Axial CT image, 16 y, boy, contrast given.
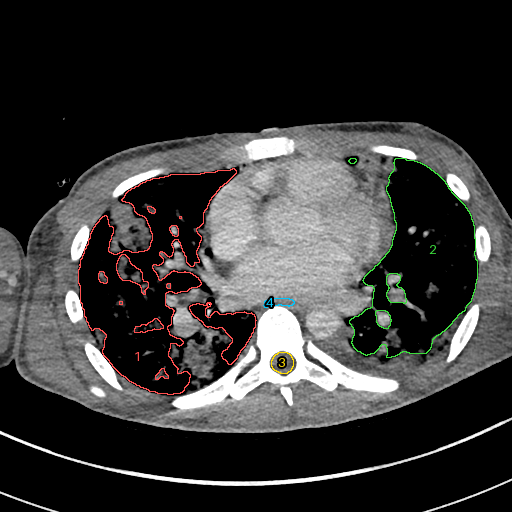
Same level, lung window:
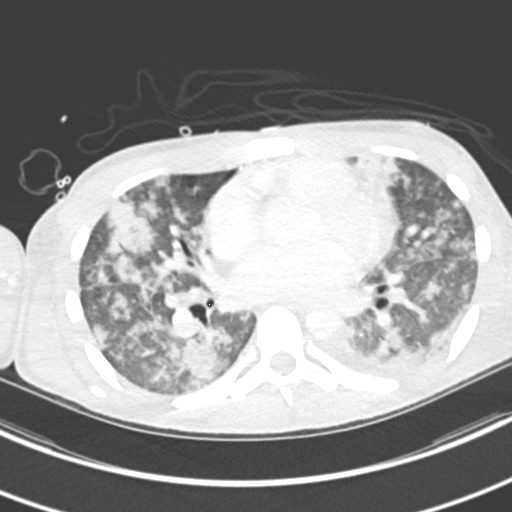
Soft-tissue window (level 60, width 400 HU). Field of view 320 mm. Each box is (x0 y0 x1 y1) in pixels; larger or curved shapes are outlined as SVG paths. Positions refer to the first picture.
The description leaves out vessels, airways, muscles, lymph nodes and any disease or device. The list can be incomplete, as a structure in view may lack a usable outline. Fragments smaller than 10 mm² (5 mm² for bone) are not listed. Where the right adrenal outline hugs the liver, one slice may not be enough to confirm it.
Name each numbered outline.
1: right lung
2: left lung
3: spinal canal
4: esophagus
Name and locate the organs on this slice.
- Right lung: outline M232 168L236 173L211 198L203 213V223L196 229L201 236L196 251L199 262L190 266L175 239L171 244L172 255L169 257L161 251L159 254L163 262L152 266L160 280L173 270L185 271L198 277L201 284L187 291L165 294V304L174 310L167 328L171 335L183 341L179 346L171 343L168 355L178 373L187 371L190 374L189 382L180 393L149 391L121 375L103 355L106 335L98 328L91 330L80 302V259L93 227L104 215L113 227L110 252H137L149 247L152 234L146 219L137 214L130 203L121 200L131 188L170 174H199Z with a hole M172 225L178 229L176 236L169 229Z with a hole M122 254L140 270L142 279L148 283L144 294L139 284L119 276L116 264Z with a hole M100 271L107 278L105 283L98 278Z with a hole M155 318L162 328L134 331L136 326L146 325Z with a hole M162 368L168 377L160 376L156 379L155 376Z; outline M207 302L211 303L210 306L205 309V314L208 317L214 311H217L220 314H232L244 311L247 313L251 312L255 316L256 320L253 332L237 358L231 364H228L222 358L221 353L227 348L232 339L221 327L214 328L205 326L191 313L189 309V306L192 304L199 303L205 305Z
- Heart: outline M302 157L341 162L379 184L392 222L389 245L363 275L330 291L309 296L267 297L242 292L223 279L212 259L208 234L210 206L217 194L240 172L269 162Z
- Esophagus: (263 298 294 307)
- Spinal canal: (271 352 293 373)
- Left lung: (348 158 356 163); outline M395 158L414 160L429 167L465 205L474 225L477 279L465 310L432 340L426 353L403 351L386 357L387 349L382 344L374 353L365 355L351 343L354 330L349 320L372 306L374 289L362 280L392 244L396 223L386 186Z with a hole M390 273L400 276L396 285L404 291V303L391 302L386 295L389 288L386 277Z with a hole M377 310H384L390 316L387 328L377 323Z
- Skeleton: (65 291 82 322); (71 226 88 259); outline M87 343L91 344L96 348L110 365L121 389L115 388L108 383L92 365L85 351V345Z; (91 387 104 396); outline M150 170H160V172L136 183L116 196L113 195L114 190L123 181Z; outline M274 306L285 308L297 320L304 341L301 347L303 355L308 361L331 373L308 351L310 341L343 366L364 375L393 380L397 387L380 393L355 390L338 383L332 390H327L302 378L283 385L292 392L291 405L280 391L282 385L270 381L257 385L239 400L228 393L219 402L195 408L181 409L173 404L177 398L217 381L246 356L251 346L255 356L240 367L233 382L254 367L261 356L257 344L258 322Z with a hole M280 350L289 352L296 359V367L286 376H281L269 366L270 358Z; (245 137 294 159); outline M378 146H389L393 148L409 150L415 155V158L411 159L398 155H388L375 151L373 149Z; outline M448 174H453L461 180L467 188L469 194L467 199H462L451 189L447 181Z; outline M474 305L478 306V317L474 330L459 353L453 359L448 361L447 359L450 353L452 338L465 315Z; (476 226 490 261)
- Outer skin contour: outline M367 120L414 122L447 136L470 156L510 212V359L425 399L382 415L332 427L267 434L177 431L115 419L40 389L11 367H1V228L18 238L26 237L73 182L93 165L128 148L181 136Z